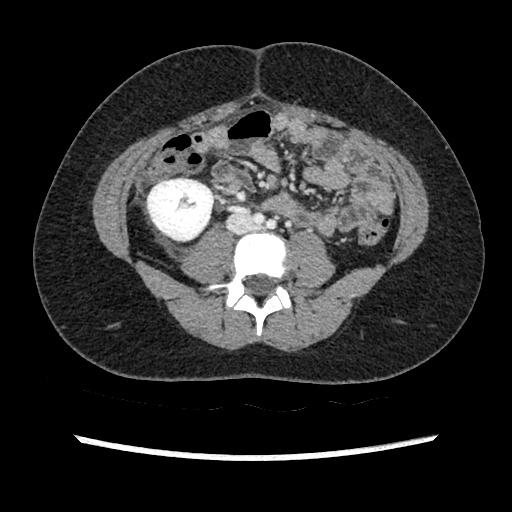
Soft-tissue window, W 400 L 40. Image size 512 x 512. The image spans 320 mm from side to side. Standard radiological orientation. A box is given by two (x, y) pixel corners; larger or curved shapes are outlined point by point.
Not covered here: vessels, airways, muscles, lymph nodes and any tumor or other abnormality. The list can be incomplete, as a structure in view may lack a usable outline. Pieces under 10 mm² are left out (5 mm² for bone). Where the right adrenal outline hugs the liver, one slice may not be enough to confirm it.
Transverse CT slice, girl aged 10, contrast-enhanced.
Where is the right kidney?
Outline (174, 178) (198, 180) (210, 189) (213, 196) (207, 225) (194, 239) (186, 242) (175, 241) (160, 232) (150, 219) (147, 210) (147, 197) (151, 188) (155, 184); 13.4 cm².
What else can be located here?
Small intestine: outline (259, 109) (274, 110) (338, 130) (374, 150) (384, 162) (393, 183) (395, 201) (390, 214) (362, 221) (347, 233) (327, 237) (311, 227) (299, 227) (287, 217) (262, 209) (262, 202) (282, 188) (311, 211) (344, 207) (350, 198) (348, 186) (335, 189) (312, 185) (302, 177) (305, 167) (320, 167) (322, 163) (313, 157) (307, 144) (292, 142) (285, 132) (274, 135) (267, 142) (277, 154) (281, 173) (250, 157) (215, 150) (201, 151) (193, 147) (195, 131) (214, 128); outline (220, 159) (237, 166) (246, 172) (253, 179) (256, 186) (256, 192) (253, 193) (243, 186) (232, 181) (222, 181) (216, 179) (211, 172) (211, 166); (266, 174)-(278, 189); 48.7 cm²
Large intestine: outline (180, 132) (191, 134) (190, 146) (193, 150) (204, 156) (206, 160) (204, 168) (196, 174) (162, 179) (153, 183) (143, 192) (137, 191) (136, 180) (140, 171) (151, 161) (165, 139); (357, 218)-(390, 247); 11.6 cm²
Bones: outline (253, 233) (273, 235) (283, 243) (285, 255) (281, 265) (284, 269) (279, 277) (261, 272) (245, 275) (241, 279) (244, 288) (242, 294) (250, 297) (261, 309) (272, 296) (277, 294) (276, 290) (280, 287) (286, 291) (290, 303) (289, 307) (283, 306) (265, 316) (259, 335) (256, 332) (255, 316) (249, 311) (236, 310) (233, 306) (229, 306) (226, 303) (229, 292) (225, 286) (212, 287) (229, 284) (233, 280) (236, 274) (234, 256) (238, 242) (246, 235)
Skin surface: outline (281, 42) (320, 44) (362, 60) (407, 94) (439, 130) (467, 178) (481, 224) (483, 275) (469, 315) (452, 339) (423, 363) (394, 377) (366, 383) (326, 385) (258, 377) (151, 381) (123, 377) (98, 367) (76, 352) (56, 331) (40, 300) (33, 272) (32, 251) (38, 217) (64, 155) (102, 102) (152, 62) (198, 46) (260, 47)